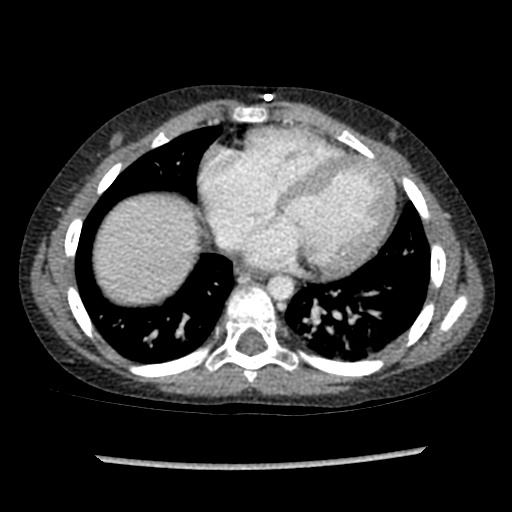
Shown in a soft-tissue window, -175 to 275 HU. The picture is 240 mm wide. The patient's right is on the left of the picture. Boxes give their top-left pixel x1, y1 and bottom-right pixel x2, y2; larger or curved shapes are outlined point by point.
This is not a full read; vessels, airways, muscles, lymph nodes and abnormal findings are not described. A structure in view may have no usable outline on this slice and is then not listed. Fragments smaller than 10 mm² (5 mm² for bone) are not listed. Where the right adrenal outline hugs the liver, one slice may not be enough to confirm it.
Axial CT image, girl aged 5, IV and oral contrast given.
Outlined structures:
Spinal canal: outline [250, 329, 257, 331, 263, 339, 262, 349, 255, 354, 243, 353, 239, 347, 239, 341, 242, 334]
Right lung: outline [216, 126, 220, 132, 204, 149, 195, 168, 193, 197, 179, 189, 142, 189, 124, 195, 102, 215, 91, 240, 89, 268, 99, 295, 119, 311, 112, 317, 106, 313, 96, 313, 96, 303, 93, 301, 87, 305, 82, 299, 76, 275, 76, 252, 86, 219, 114, 181, 144, 155, 189, 132]; outline [136, 325, 143, 327, 141, 330, 140, 347, 138, 354, 135, 356, 131, 356, 122, 351, 120, 333, 123, 330]; outline [205, 254, 222, 256, 231, 263, 233, 282, 213, 326, 205, 338, 195, 345, 186, 330, 192, 316, 187, 311, 179, 309, 177, 311, 178, 319, 171, 328, 170, 334, 167, 337, 162, 337, 162, 330, 174, 320, 170, 314, 164, 313, 163, 306, 187, 285]; 21.2 cm²
Left lung: outline [409, 203, 417, 213, 429, 252, 425, 296, 414, 319, 383, 348, 362, 359, 349, 361, 314, 353, 286, 325, 283, 314, 288, 302, 302, 285, 344, 280, 375, 258] with a hole [384, 283, 392, 285, 393, 289, 375, 298, 364, 296, 359, 291, 372, 286, 378, 288] with a hole [315, 303, 324, 312, 321, 321, 313, 326, 305, 320] with a hole [378, 307, 384, 312, 382, 320, 370, 313, 371, 309]; 24.9 cm²
Heart: outline [265, 124, 284, 124, 311, 131, 369, 158, 390, 175, 396, 189, 393, 216, 385, 237, 371, 256, 335, 277, 310, 279, 257, 267, 217, 242, 200, 206, 197, 187, 200, 162, 206, 151, 221, 138]; 52.1 cm²
Esophagus: x1=236 y1=264 x2=268 y2=280
Right breast: outline [198, 87, 211, 89, 214, 93, 166, 118, 94, 167, 74, 173, 72, 161, 76, 150, 106, 123, 157, 96]; 8.3 cm²
Left breast: outline [308, 90, 335, 94, 391, 117, 425, 145, 449, 175, 450, 181, 428, 180, 390, 145, 309, 103, 305, 97]; 8.0 cm²
Liver: outline [148, 193, 174, 194, 188, 201, 195, 218, 196, 256, 183, 283, 163, 300, 149, 306, 112, 301, 102, 294, 92, 275, 98, 230, 104, 215, 112, 207]; 21.4 cm²
Bones: x1=64 y1=220 x2=81 y2=255; outline [71, 289, 73, 289, 77, 293, 89, 318, 91, 333, 90, 335, 88, 335, 82, 329, 72, 312, 68, 301, 68, 292]; x1=98 y1=164 x2=120 y2=192; outline [205, 350, 207, 351, 206, 354, 198, 364, 175, 374, 150, 377, 137, 374, 133, 371, 133, 369, 136, 367, 171, 362, 190, 354, 203, 352]; x1=152 y1=132 x2=168 y2=146; outline [254, 288, 263, 291, 271, 302, 275, 322, 274, 336, 278, 345, 295, 353, 297, 361, 296, 366, 291, 370, 275, 362, 252, 369, 251, 371, 256, 375, 250, 381, 244, 374, 247, 369, 236, 363, 226, 361, 216, 369, 210, 370, 206, 362, 226, 341, 228, 336, 226, 324, 230, 320, 228, 314, 230, 302, 237, 294, 252, 294] with a hole [250, 326, 262, 334, 268, 345, 265, 351, 253, 356, 242, 354, 235, 349, 239, 335]; x1=234 y1=107 x2=265 y2=121; outline [301, 352, 313, 359, 320, 358, 350, 363, 359, 361, 377, 361, 379, 362, 380, 366, 376, 370, 360, 376, 344, 376, 331, 374, 312, 365, 301, 356]; x1=338 y1=131 x2=372 y2=157; x1=403 y1=179 x2=428 y2=216; outline [429, 305, 433, 308, 433, 310, 431, 319, 427, 327, 413, 343, 409, 344, 408, 342, 410, 330, 414, 322, 425, 307]; outline [435, 246, 440, 248, 445, 255, 445, 271, 443, 279, 439, 285, 435, 283, 431, 276, 431, 254, 432, 249]; x1=441 y1=296 x2=466 y2=329
Skin surface: outline [208, 84, 290, 86, 346, 96, 391, 116, 429, 149, 474, 216, 487, 246, 494, 275, 494, 302, 487, 327, 471, 354, 454, 372, 420, 391, 344, 409, 194, 406, 147, 401, 100, 390, 69, 373, 50, 355, 27, 317, 18, 279, 22, 242, 36, 205, 74, 152, 108, 120, 164, 92]